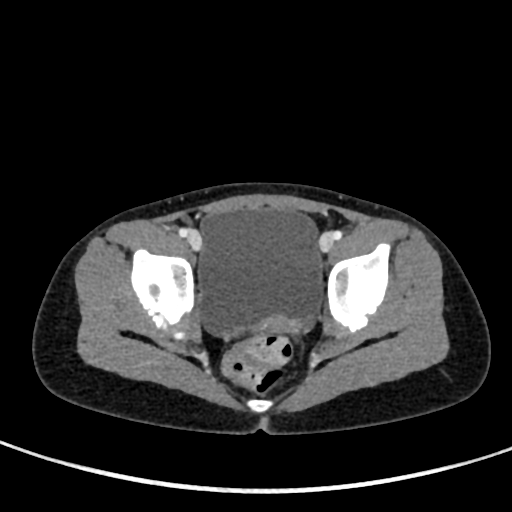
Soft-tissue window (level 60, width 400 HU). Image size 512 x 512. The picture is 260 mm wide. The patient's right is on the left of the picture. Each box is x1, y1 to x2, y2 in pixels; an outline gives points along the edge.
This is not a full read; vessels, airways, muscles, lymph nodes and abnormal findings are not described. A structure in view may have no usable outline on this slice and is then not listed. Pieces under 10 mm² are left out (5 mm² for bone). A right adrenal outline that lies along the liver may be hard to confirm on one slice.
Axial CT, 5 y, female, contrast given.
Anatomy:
Urinary bladder: outline [241, 208, 288, 209, 314, 221, 322, 261, 322, 298, 318, 310, 309, 317, 291, 319, 276, 315, 237, 333, 217, 337, 203, 328, 200, 317, 200, 222, 209, 214]
Rectum: outline [260, 335, 283, 336, 289, 340, 292, 347, 292, 354, 283, 375, 265, 393, 255, 393, 238, 385, 221, 370, 221, 360, 228, 348]
Uterus and cervix: x1=254 y1=317 x2=294 y2=332
Bones: outline [141, 249, 154, 255, 182, 258, 189, 264, 193, 280, 193, 304, 175, 323, 166, 321, 165, 326, 156, 325, 132, 286, 134, 254]; x1=249 y1=400 x2=270 y2=411; outline [379, 244, 389, 246, 385, 292, 375, 311, 366, 315, 366, 324, 351, 331, 332, 315, 328, 300, 328, 279, 337, 263, 369, 254]
Skin surface: outline [241, 182, 280, 182, 333, 190, 399, 210, 432, 231, 461, 267, 487, 324, 489, 366, 477, 390, 451, 409, 429, 417, 376, 429, 310, 437, 261, 434, 218, 437, 166, 431, 88, 413, 54, 395, 36, 371, 32, 336, 46, 289, 72, 246, 103, 221, 130, 208, 200, 188]